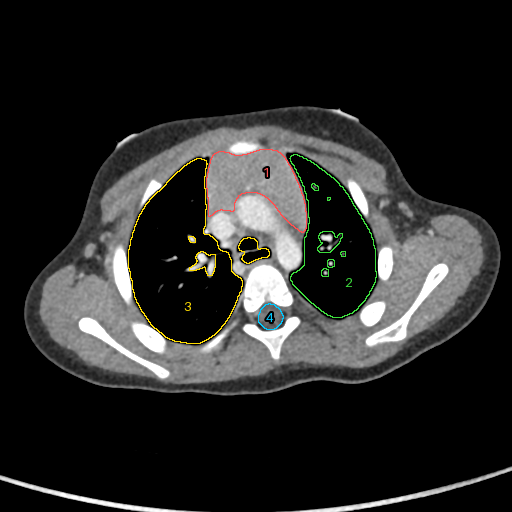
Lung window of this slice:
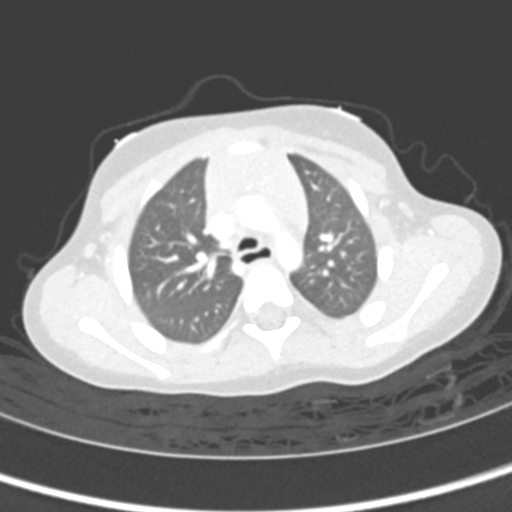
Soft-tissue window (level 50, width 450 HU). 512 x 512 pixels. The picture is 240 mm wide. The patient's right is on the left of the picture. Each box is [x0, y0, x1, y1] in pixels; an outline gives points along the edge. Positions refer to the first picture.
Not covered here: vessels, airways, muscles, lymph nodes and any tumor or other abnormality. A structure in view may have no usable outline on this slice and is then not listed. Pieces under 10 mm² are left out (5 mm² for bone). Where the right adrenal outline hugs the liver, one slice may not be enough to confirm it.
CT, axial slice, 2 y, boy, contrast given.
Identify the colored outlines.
1: thymus
2: left lung
3: right lung
4: spinal canal
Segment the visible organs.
Right lung: outline 196,158 207,163 203,232 212,236 221,250 228,252 231,270 241,278 242,286 221,328 200,343 186,343 165,337 141,311 132,289 128,249 134,226 145,204 177,171 with a hole 201,251 215,255 211,275 207,274 204,266 189,269; [238, 237, 269, 263]. The thymus is at outline 259,149 277,150 290,165 305,203 306,228 303,232 291,225 266,197 256,192 239,195 233,211 221,209 208,216 206,177 212,155 218,151 241,155. Esophagus at [238, 245, 273, 266]. Spinal canal: [258, 303, 283, 329]. Left lung at outline 293,154 310,160 343,187 373,239 375,282 358,308 342,317 332,317 321,311 290,280 291,274 304,264 304,237 309,222 304,187 289,158 with a hole 323,231 331,231 335,237 342,234 329,252 317,249 322,243 318,236. Skeleton at outline 83,317 89,317 95,320 104,329 106,333 117,343 137,356 162,367 169,373 168,375 166,377 158,376 149,368 128,357 98,337 82,331 78,324; [113, 247, 130, 302]; [132, 323, 164, 352]; [142, 180, 160, 202]; [204, 333, 224, 350]; outline 291,317 296,317 299,320 299,323 281,343 279,349 279,356 276,359 272,356 270,350 262,341 251,336 243,328 247,324 253,324 261,331 278,330 282,328 287,319; [244, 264, 292, 312]; [348, 181, 367, 214]; [360, 302, 385, 326]; outline 439,263 445,264 448,268 448,271 441,281 427,295 410,316 406,326 405,337 396,341 383,341 373,345 368,345 366,343 366,340 371,335 397,321 411,307 420,293 427,275 431,269; [378, 247, 393, 279]. Outer skin contour at outline 284,106 331,108 356,118 387,147 417,191 433,200 468,210 489,225 499,246 499,268 481,310 446,341 380,377 359,383 313,381 253,395 166,393 98,385 53,363 36,346 28,332 24,317 26,298 36,277 65,246 78,226 92,183 104,161 117,148 152,132 165,122.